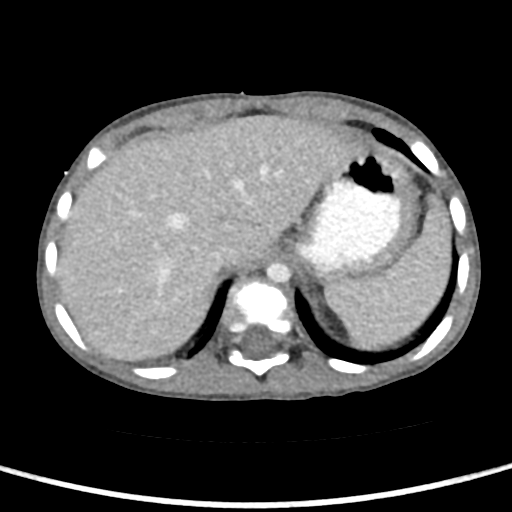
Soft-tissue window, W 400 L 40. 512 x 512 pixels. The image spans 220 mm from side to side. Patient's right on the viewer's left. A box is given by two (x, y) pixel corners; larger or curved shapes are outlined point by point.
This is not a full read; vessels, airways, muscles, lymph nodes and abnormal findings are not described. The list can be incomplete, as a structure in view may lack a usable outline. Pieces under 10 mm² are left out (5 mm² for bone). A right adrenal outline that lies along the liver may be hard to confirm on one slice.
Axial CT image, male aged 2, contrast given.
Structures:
Spinal canal: (243, 327)-(273, 359). The left lung is at outline (299, 301) (303, 303) (303, 306) (309, 317) (310, 323) (323, 339) (337, 350) (344, 352) (349, 356) (355, 356) (361, 360) (343, 359) (326, 352) (314, 340) (300, 316) (298, 307); outline (378, 131) (386, 132) (401, 141) (410, 152) (412, 158) (403, 151) (381, 140) (377, 136); (378, 350)-(403, 359). The liver is at outline (258, 115) (296, 118) (343, 130) (356, 136) (362, 148) (324, 179) (270, 255) (258, 261) (244, 262) (242, 253) (229, 246) (221, 246) (209, 254) (214, 269) (209, 304) (195, 330) (177, 349) (160, 357) (139, 361) (113, 359) (97, 352) (73, 320) (60, 288) (64, 235) (74, 204) (85, 185) (112, 157) (133, 144) (173, 136) (216, 122). Spleen at outline (428, 192) (442, 199) (451, 228) (449, 266) (443, 291) (424, 320) (396, 345) (384, 349) (354, 347) (347, 339) (348, 330) (344, 322) (328, 303) (324, 287) (342, 280) (370, 278) (394, 266) (422, 232) (429, 211). Stomach at outline (369, 148) (395, 156) (413, 177) (420, 198) (417, 233) (404, 253) (382, 271) (319, 283) (295, 258) (294, 238) (306, 225) (312, 207) (322, 197) (326, 180). Left adrenal gland: (310, 280)-(326, 307). Bones at (45, 242)-(56, 273); outline (58, 304) (65, 310) (74, 325) (84, 348) (79, 346) (72, 339) (60, 323) (56, 315) (56, 305); (57, 192)-(71, 218); (88, 148)-(105, 168); (135, 367)-(175, 378); outline (234, 351) (239, 352) (245, 360) (259, 361) (275, 357) (278, 354) (286, 354) (288, 358) (283, 363) (273, 365) (262, 373) (258, 374) (247, 367) (239, 366) (232, 363) (229, 358); (234, 282)-(289, 332); (329, 359)-(365, 373); (411, 142)-(437, 173); outline (447, 317) (451, 318) (451, 323) (446, 334) (426, 354) (414, 359) (414, 356) (421, 350) (436, 328); (450, 197)-(465, 231); (458, 254)-(468, 291). Skin surface: outline (298, 91) (346, 94) (391, 110) (430, 141) (456, 176) (472, 213) (480, 254) (477, 300) (471, 319) (456, 344) (425, 369) (391, 383) (354, 393) (298, 400) (210, 401) (153, 395) (106, 380) (69, 356) (55, 340) (43, 317) (37, 292) (36, 262) (40, 232) (51, 198) (85, 145) (117, 118) (163, 100) (216, 92) (277, 94).